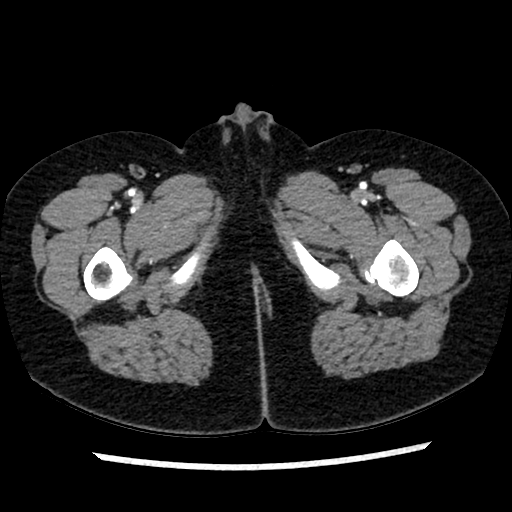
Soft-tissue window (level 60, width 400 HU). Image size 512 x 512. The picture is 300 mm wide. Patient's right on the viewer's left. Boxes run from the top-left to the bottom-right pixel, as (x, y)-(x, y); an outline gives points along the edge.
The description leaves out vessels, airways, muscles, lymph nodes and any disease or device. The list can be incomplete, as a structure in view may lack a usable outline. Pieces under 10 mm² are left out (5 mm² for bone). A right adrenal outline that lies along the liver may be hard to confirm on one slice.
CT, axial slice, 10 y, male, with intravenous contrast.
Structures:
Right proximal femur: outline (103, 247) (108, 247) (117, 254) (132, 280) (115, 295) (106, 299) (96, 299) (87, 291) (83, 280) (83, 273) (94, 254); 6.2 cm²
Left proximal femur: outline (391, 239) (397, 241) (401, 245) (417, 266) (417, 285) (413, 291) (406, 295) (394, 295) (365, 278) (366, 270) (384, 245); 7.0 cm²
Other bones: outline (196, 254) (198, 258) (190, 276) (184, 282) (176, 283) (172, 277) (173, 275) (192, 256); outline (294, 241) (299, 242) (309, 254) (321, 265) (338, 275) (339, 278) (336, 285) (325, 289) (318, 287) (312, 282) (300, 262) (294, 248)
Skin surface: outline (240, 106) (265, 112) (311, 142) (361, 129) (405, 134) (457, 155) (490, 183) (510, 215) (510, 297) (489, 358) (469, 387) (403, 419) (350, 433) (299, 435) (264, 427) (231, 436) (178, 437) (122, 427) (83, 413) (55, 397) (32, 377) (16, 343) (1, 297) (1, 213) (17, 181) (43, 158) (80, 140) (108, 132) (135, 131) (178, 142)